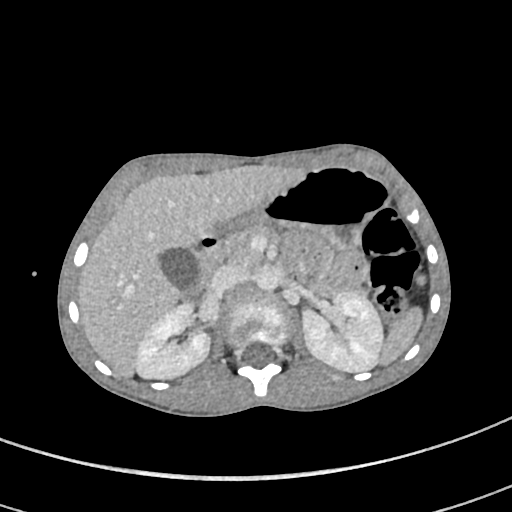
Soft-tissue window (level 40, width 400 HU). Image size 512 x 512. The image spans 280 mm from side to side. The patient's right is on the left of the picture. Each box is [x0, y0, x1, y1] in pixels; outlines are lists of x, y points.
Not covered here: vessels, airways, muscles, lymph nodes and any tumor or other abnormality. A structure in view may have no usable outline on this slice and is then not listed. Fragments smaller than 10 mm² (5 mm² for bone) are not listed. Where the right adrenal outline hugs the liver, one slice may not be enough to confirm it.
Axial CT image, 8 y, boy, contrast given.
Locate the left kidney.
Outline 342,292 365,296 374,306 381,323 383,340 377,363 365,371 346,372 331,367 317,359 304,342 302,313 305,308 322,316 334,333 344,333 345,318 332,303 333,298; 13.7 cm².
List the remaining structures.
Liver: outline 256,164 304,171 259,203 210,225 186,245 167,245 157,252 155,263 177,291 178,297 174,304 149,322 137,338 132,354 133,376 120,376 91,345 79,307 80,278 97,236 125,198 155,176 200,175; 54.5 cm²
Right kidney: outline 183,303 192,304 195,307 195,318 182,333 170,335 167,341 173,345 179,345 192,333 202,331 210,338 208,356 185,374 172,380 140,377 136,372 135,355 143,332 160,315; 11.7 cm²
Gallbladder: [157, 246, 201, 290]; 4.5 cm²
Duodenum: outline 209,229 212,229 221,241 215,250 212,262 213,270 207,290 202,300 199,304 196,305 192,302 184,301 181,298 180,294 196,288 202,281 202,265 190,245 200,234; 3.8 cm²
Stomach: outline 328,166 364,170 381,180 390,192 389,200 362,224 351,249 335,250 321,234 288,225 252,224 224,237 214,230 216,224 255,208 307,172; 22.4 cm²
Pancreas: outline 255,225 271,225 276,229 276,236 271,241 260,234 254,235 249,240 250,248 254,251 260,251 262,253 260,260 252,265 224,264 216,266 216,253 223,240 244,228; outline 322,279 336,280 345,284 357,286 363,289 366,292 366,294 364,295 354,291 340,291 330,298 325,297 314,292 308,286 310,282; 6.5 cm²
Spinal canal: [242, 341, 273, 366]
Small intestine: outline 287,227 306,230 323,237 332,250 337,253 358,250 367,265 367,273 363,282 352,284 332,277 312,279 305,284 297,281 279,260 281,235; 10.2 cm²
Large intestine: outline 390,204 415,237 424,261 413,278 412,288 406,293 410,302 409,309 385,328 370,293 369,266 360,247 360,236 367,220; 14.9 cm²
Spleen: outline 414,306 419,306 423,313 422,323 417,335 410,346 401,355 390,364 381,366 379,364 380,356 390,327; [415, 274, 427, 285]; 4.6 cm²
Bones: [69, 303, 77, 321]; [74, 244, 87, 265]; [96, 362, 109, 373]; [154, 383, 166, 389]; outline 269,364 275,364 278,366 279,371 270,378 267,383 265,393 263,395 258,395 254,391 254,386 251,380 241,375 239,373 239,370 245,366 249,366 259,370; [356, 373, 369, 379]; [406, 346, 418, 358]; [409, 211, 418, 222]; [428, 246, 437, 262]; [430, 295, 439, 311]
Skin surface: outline 329,144 354,144 384,156 417,193 439,233 449,267 449,312 433,352 414,373 388,389 334,409 290,411 260,406 215,417 186,417 125,399 99,385 76,364 60,331 58,280 68,247 80,223 119,168 142,156 168,152 213,152 254,157